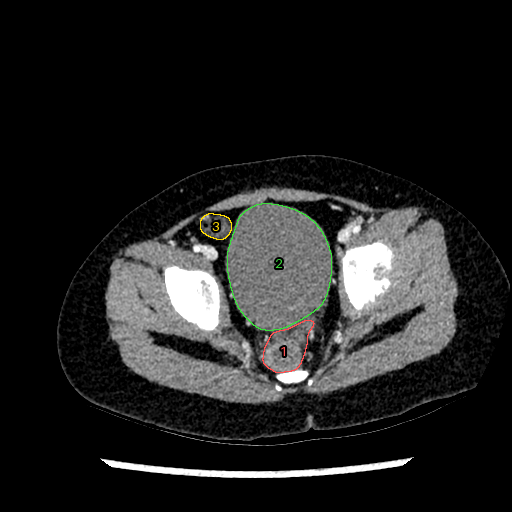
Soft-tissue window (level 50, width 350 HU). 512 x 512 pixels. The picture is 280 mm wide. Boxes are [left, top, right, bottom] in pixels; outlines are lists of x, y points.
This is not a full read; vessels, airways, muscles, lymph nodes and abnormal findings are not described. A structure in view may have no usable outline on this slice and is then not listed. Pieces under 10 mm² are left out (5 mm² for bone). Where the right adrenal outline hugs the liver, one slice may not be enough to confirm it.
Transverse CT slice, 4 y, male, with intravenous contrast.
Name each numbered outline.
1: rectum
2: urinary bladder
3: small intestine
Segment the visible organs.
Small intestine: [200, 213, 231, 239]. Urinary bladder: outline 261,203 286,206 308,216 322,231 331,253 330,282 322,304 302,319 273,330 260,329 243,315 233,297 227,272 227,251 237,220 245,210. The rectum is at [262, 320, 314, 372]. Bones: outline 173,266 184,270 203,271 214,279 218,287 219,310 218,323 213,329 206,330 199,327 197,324 184,318 174,308 165,285 165,270; [277, 370, 307, 382]; [343, 242, 392, 309]. The skin surface is at outline 298,155 344,158 404,178 451,205 482,235 510,278 510,297 493,349 477,381 462,393 381,421 250,441 215,441 171,433 113,415 86,400 64,373 58,354 57,332 68,287 95,246 133,209 191,174 218,166.